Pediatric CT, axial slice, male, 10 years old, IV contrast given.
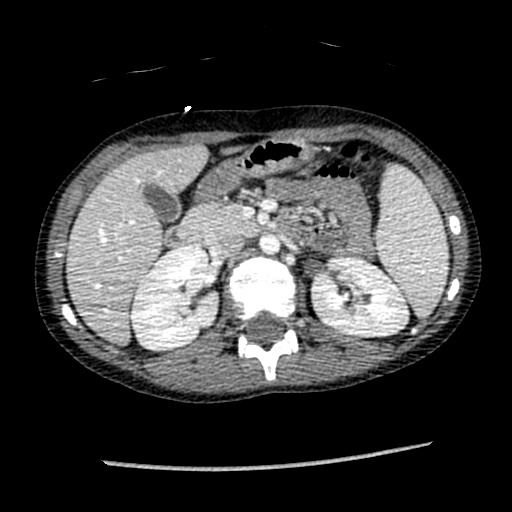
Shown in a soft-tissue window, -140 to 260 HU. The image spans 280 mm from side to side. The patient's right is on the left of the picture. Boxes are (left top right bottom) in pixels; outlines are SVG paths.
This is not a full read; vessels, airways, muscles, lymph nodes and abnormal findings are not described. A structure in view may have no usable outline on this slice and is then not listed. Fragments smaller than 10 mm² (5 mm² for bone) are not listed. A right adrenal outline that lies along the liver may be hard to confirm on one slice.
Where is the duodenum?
At (164 225 202 247).
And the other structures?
- Liver: outline M190 144L205 146L209 154L201 170L187 185L174 192L162 183L147 180L140 187L141 199L161 224L162 246L131 295L127 342L122 346L110 343L79 316L68 289L65 266L74 222L93 189L116 166L139 154Z; (220 145 246 155)
- Right kidney: outline M190 245L199 246L207 254L213 281L201 292L214 290L218 294L216 316L189 343L163 351L149 350L139 343L132 327L134 295L141 280L163 255L174 248Z
- Gallbladder: (142 183 180 221)
- Pancreas: (181 202 261 238)
- Stomach: outline M277 137L308 142L314 152L312 158L305 165L296 169L246 179L229 191L215 197L204 198L198 194L199 182L212 170L262 141Z
- Spinal canal: (246 316 283 346)
- Small intestine: outline M325 165L344 166L357 175L371 212L370 234L374 259L348 253L321 255L307 251L276 226L278 217L289 215L302 223L331 230L341 227L333 209L322 200L285 203L269 197L265 192L264 183L270 178H304Z
- Left kidney: outline M339 256L366 260L393 282L408 309L407 323L401 330L391 335L362 338L331 329L317 318L310 295L312 280L326 269L330 259Z
- Spleen: outline M391 162L401 164L424 184L435 203L447 238V278L436 306L425 318L415 313L381 264L376 250L381 175Z
- Skeleton: (62 305 76 324); outline M259 257L283 264L293 279L294 289L290 298L292 307L285 315L265 306L246 314V308L233 297L230 282L234 271L250 259Z; outline M289 330H292L295 333L297 350L292 351L289 354L283 353L277 358L274 371V379L270 380L266 378L265 370L261 362L256 357L241 356L239 353L238 344L241 336H243L248 344L257 345L264 351H269L278 341H281L284 338V335Z; (447 279 459 299); (449 216 460 234)
- Outer skin contour: outline M308 104L359 109L399 124L430 148L459 182L477 226L481 274L467 313L439 347L402 369L341 389L274 393L231 402L194 404L154 397L110 381L83 366L60 346L48 331L36 300V245L52 196L94 147L122 128L161 114L181 110L259 109Z